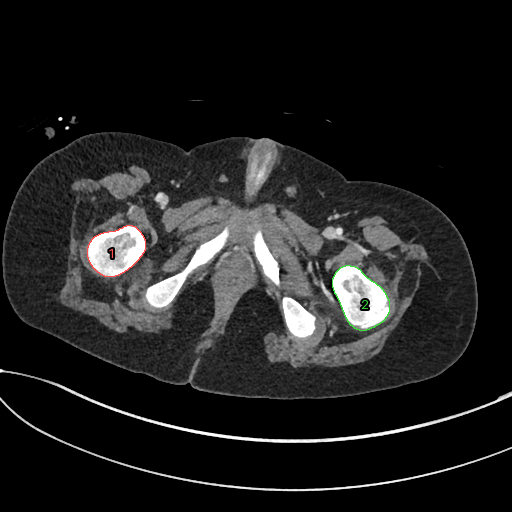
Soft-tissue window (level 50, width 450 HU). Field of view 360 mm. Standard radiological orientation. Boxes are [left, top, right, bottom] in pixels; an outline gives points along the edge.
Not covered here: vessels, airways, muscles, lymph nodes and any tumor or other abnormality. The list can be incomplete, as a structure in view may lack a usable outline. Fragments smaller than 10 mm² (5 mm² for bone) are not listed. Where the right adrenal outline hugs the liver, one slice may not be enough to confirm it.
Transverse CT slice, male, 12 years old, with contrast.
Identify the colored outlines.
1: right proximal femur
2: left proximal femur
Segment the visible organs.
- Right proximal femur: [87, 225, 145, 276]
- Left proximal femur: outline 345,265 355,266 360,269 368,278 383,289 389,300 387,316 374,327 366,330 356,329 349,324 344,315 332,287 332,278 335,272
- Other bones: outline 226,229 227,236 223,245 206,262 198,265 186,275 176,294 166,305 157,307 148,301 146,297 148,288 181,273 187,267 196,251 202,244 215,238; outline 258,232 261,234 264,243 277,263 279,280 277,284 264,273 262,265 256,256 254,249 254,239; [282, 297, 315, 337]
- Skin surface: outline 100,132 137,134 181,148 233,137 265,138 300,150 351,180 387,184 425,199 455,226 473,267 477,312 467,346 445,370 416,383 346,397 268,399 262,396 217,395 186,385 166,383 103,361 29,325 13,309 1,281 1,235 12,203 20,186 39,162 81,136